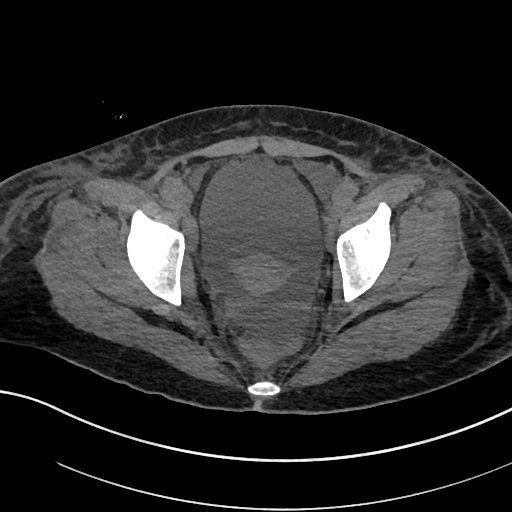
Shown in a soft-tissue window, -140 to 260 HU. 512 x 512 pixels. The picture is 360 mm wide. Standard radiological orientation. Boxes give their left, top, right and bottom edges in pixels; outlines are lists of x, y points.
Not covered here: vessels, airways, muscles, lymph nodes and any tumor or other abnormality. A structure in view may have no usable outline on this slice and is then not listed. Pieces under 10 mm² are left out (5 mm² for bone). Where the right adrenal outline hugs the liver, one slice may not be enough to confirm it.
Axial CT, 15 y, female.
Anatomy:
- Small intestine: outline (189, 212) (192, 212) (195, 215) (199, 224) (199, 248) (195, 253) (189, 253) (187, 251) (186, 237) (182, 229) (182, 220)
- Urinary bladder: outline (306, 237) (314, 237) (320, 243) (321, 258) (318, 261) (305, 264) (294, 264) (286, 261) (276, 254) (275, 249) (280, 245)
- Rectum: outline (240, 336) (248, 340) (259, 340) (275, 344) (283, 344) (291, 338) (298, 337) (304, 341) (304, 345) (298, 351) (280, 358) (270, 366) (264, 369) (259, 369) (239, 351) (238, 338)
- Uterus and cervix: outline (253, 252) (263, 252) (294, 266) (297, 270) (271, 293) (263, 297) (254, 297) (240, 285) (231, 266) (232, 260)
- Gonads (ovaries): outline (169, 176) (177, 178) (190, 190) (192, 194) (190, 200) (186, 202) (178, 202) (169, 199) (164, 195) (162, 185) (164, 180); outline (344, 178) (352, 179) (356, 183) (358, 191) (352, 200) (337, 202) (332, 198) (331, 195) (341, 180)
- Bones: outline (137, 210) (183, 236) (184, 252) (180, 268) (180, 303) (178, 305) (153, 293) (140, 279) (129, 261) (127, 238) (132, 217); outline (261, 382) (268, 382) (276, 386) (279, 390) (272, 394) (256, 394) (248, 389) (251, 386); outline (381, 202) (390, 209) (389, 255) (371, 286) (352, 300) (346, 301) (337, 257) (338, 238) (354, 226) (369, 219)
- Skin surface: outline (235, 104) (297, 106) (343, 114) (382, 126) (440, 154) (509, 208) (510, 359) (424, 395) (356, 411) (299, 415) (203, 409) (137, 391) (40, 349) (1, 343) (0, 181) (32, 166) (69, 156) (175, 116)